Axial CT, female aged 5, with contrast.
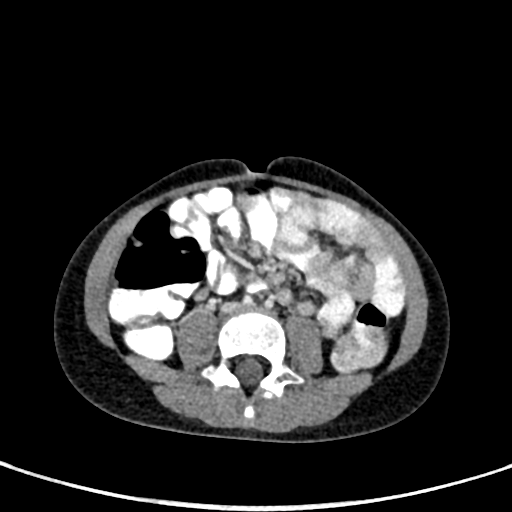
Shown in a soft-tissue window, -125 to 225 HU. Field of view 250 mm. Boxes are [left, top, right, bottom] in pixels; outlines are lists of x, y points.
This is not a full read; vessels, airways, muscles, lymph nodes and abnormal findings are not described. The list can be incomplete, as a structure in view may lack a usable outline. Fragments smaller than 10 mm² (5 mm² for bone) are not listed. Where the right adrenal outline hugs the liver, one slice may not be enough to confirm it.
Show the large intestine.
Outline 155,209 163,209 169,214 170,230 175,237 194,236 206,259 202,283 191,295 181,315 169,322 174,350 163,360 131,351 123,339 123,329 113,322 108,313 111,273 116,260 138,219; outline 366,301 373,302 388,317 388,352 377,365 370,369 340,373 331,362 332,347 336,340 349,330 356,310.
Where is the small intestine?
Outline 238,182 251,182 261,189 278,186 306,191 314,197 347,206 366,219 386,240 399,265 405,286 399,314 390,316 376,302 365,299 355,308 349,327 335,339 328,339 322,336 320,322 315,316 295,313 280,303 271,290 246,292 238,287 230,293 215,293 206,278 208,260 201,242 193,233 173,233 168,207 179,197 189,198 216,186 235,189.
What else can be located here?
Bones: [204, 365, 238, 387]; outline 242,314 261,314 278,323 284,337 281,363 301,377 303,379 301,383 285,385 280,394 268,396 261,385 263,379 272,369 271,362 266,357 258,353 239,353 228,357 222,355 218,342 220,333 231,319
Skin surface: outline 285,157 318,162 355,182 413,234 433,262 447,299 449,343 441,375 426,400 401,421 379,431 314,443 251,441 165,431 125,421 87,400 64,373 53,332 60,282 86,235 127,199 189,164 222,158 259,168